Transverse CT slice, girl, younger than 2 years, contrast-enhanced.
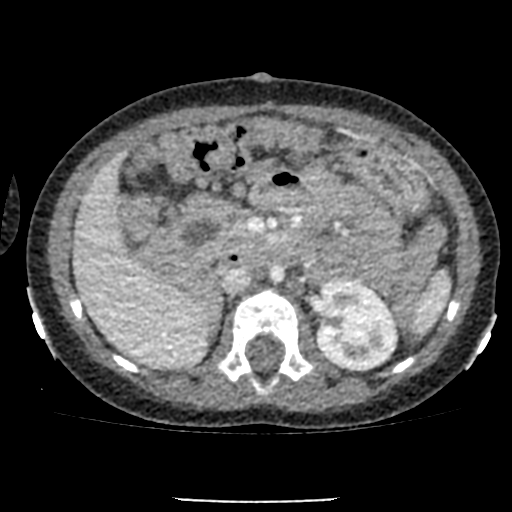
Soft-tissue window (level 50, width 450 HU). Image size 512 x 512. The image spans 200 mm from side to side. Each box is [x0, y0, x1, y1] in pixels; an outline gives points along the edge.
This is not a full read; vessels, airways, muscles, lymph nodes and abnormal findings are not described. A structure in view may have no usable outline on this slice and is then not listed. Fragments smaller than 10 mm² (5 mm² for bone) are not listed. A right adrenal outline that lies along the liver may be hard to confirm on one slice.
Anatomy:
[{"structure": "spinal canal", "location": ["outline 259,334 268,334 277,338 284,348 283,357 280,363 274,368 267,371 262,371 255,367 246,356 247,344 250,340"]},
{"structure": "liver", "location": ["outline 125,149 129,151 118,169 116,200 117,222 125,247 143,268 194,299 207,318 205,354 187,369 159,369 126,356 90,316 76,287 72,241 78,207 98,171"]},
{"structure": "spleen", "location": ["outline 442,269 446,269 450,276 451,290 449,298 439,317 429,330 423,335 418,335 415,333 412,327 415,310 428,281 436,272"]},
{"structure": "stomach", "location": ["outline 347,141 381,144 406,160 427,184 429,202 426,208 420,213 407,215 381,198 343,162 341,148"]},
{"structure": "duodenum", "location": ["outline 279,167 298,172 316,193 324,211 323,231 295,262 264,269 235,266 216,270 195,265 176,250 169,238 172,226 184,214 199,207 209,207 224,214 232,233 238,238 261,236 278,229 282,225 280,215 274,210 251,205 248,193 256,181"]},
{"structure": "small intestine", "location": ["outline 195,190 224,196 243,206 230,216 216,207 197,205 178,216 166,234 171,247 187,263 219,274 223,300 217,340 213,346 210,345 210,319 203,305 182,288 154,274 130,252 132,247 147,240 164,222 164,215 173,201", "outline 309,159 320,160 341,172 401,219 405,252 387,300 353,275 336,275 317,288 309,284 300,260 320,240 328,224 328,214 321,197 300,169"]},
{"structure": "large intestine", "location": ["outline 140,189 165,196 167,198 167,204 156,228 146,238 131,244 126,242 124,238 118,215 118,202 122,192", "outline 250,115 296,120 317,127 325,133 321,149 313,153 257,144 250,151 254,160 277,156 284,163 270,168 250,183 240,176 231,183 198,177 175,184 162,164 138,177 138,186 131,187 125,182 123,174 128,160 154,136 167,130 223,123", "outline 432,212 445,220 449,235 440,248 434,265 419,293 411,315 409,330 404,332 400,329 391,310 391,295 404,267 414,235"]},
{"structure": "left kidney", "location": ["outline 345,276 359,281 376,294 391,313 397,327 398,340 391,356 368,370 340,367 323,353 316,341 324,314 320,290 334,278"]},
{"structure": "bones", "location": ["[70, 300, 81, 318]", "[113, 355, 137, 371]", "outline 266,290 284,298 293,307 297,319 298,350 312,368 296,380 282,373 279,369 285,355 284,343 272,331 261,331 245,345 244,355 250,371 241,374 233,381 218,365 232,349 234,340 232,330 236,310 244,300", "[252, 380, 266, 393]", "[393, 357, 413, 372]", "[447, 301, 458, 320]"]},
{"structure": "skin surface", "location": ["outline 252,74 347,86 399,104 425,121 453,146 470,166 487,195 500,247 495,315 489,338 479,355 461,373 431,397 399,415 359,429 333,432 261,426 185,427 156,423 125,413 93,394 54,356 38,332 30,308 22,254 13,245 1,246 4,216 1,212 31,200 67,151 94,126 124,106 175,86"]}]